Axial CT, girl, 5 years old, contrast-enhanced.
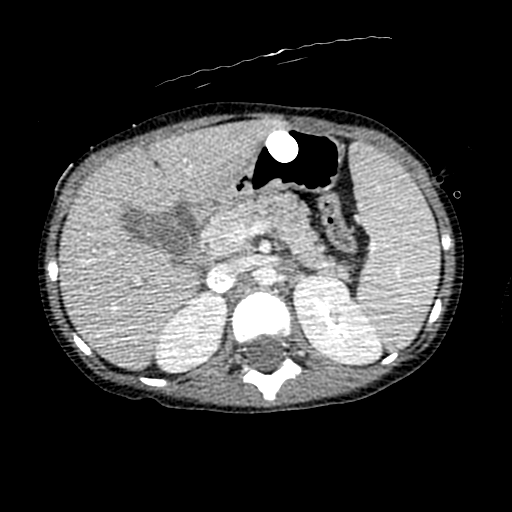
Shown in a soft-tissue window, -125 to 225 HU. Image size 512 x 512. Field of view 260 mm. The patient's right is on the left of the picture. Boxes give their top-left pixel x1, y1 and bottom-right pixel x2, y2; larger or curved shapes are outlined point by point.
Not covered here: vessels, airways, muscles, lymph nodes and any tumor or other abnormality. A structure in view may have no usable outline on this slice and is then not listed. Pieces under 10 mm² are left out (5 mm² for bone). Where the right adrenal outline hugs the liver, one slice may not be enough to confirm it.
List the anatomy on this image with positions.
Vertebral canal: x1=247 y1=339 x2=281 y2=370
Liver: outline [256, 119, 278, 120, 283, 124, 265, 136, 244, 167, 198, 213, 176, 205, 160, 210, 132, 207, 120, 212, 121, 228, 132, 240, 164, 256, 188, 265, 194, 264, 200, 280, 197, 288, 160, 324, 145, 366, 131, 369, 106, 358, 78, 331, 61, 290, 60, 241, 76, 194, 92, 173, 123, 152, 212, 126]
Gallbladder: outline [171, 208, 177, 208, 188, 214, 197, 223, 201, 235, 201, 251, 194, 257, 176, 257, 145, 245, 135, 239, 123, 225, 123, 213, 126, 211, 138, 210, 157, 214]
Spleen: outline [355, 141, 381, 150, 407, 173, 429, 209, 438, 237, 440, 270, 430, 308, 414, 339, 406, 347, 393, 351, 388, 350, 356, 296, 358, 281, 368, 259, 370, 241, 359, 216, 350, 172, 349, 146]
Stomach: outline [287, 128, 327, 134, 340, 143, 341, 168, 331, 187, 322, 191, 291, 188, 246, 203, 221, 205, 220, 193, 251, 165, 268, 137, 277, 130]
Pancreas: outline [280, 195, 292, 196, 303, 202, 324, 247, 335, 263, 334, 266, 304, 263, 292, 252, 279, 225, 262, 215, 253, 219, 230, 243, 215, 245, 206, 238, 207, 223, 220, 212]
Large bowel: outline [333, 191, 336, 192, 339, 196, 340, 212, 355, 245, 356, 252, 354, 254, 347, 253, 337, 248, 330, 241, 324, 229, 320, 216, 318, 197, 321, 194, 328, 194]
Right kidney: outline [202, 292, 218, 294, 226, 304, 226, 319, 219, 344, 212, 355, 200, 365, 179, 373, 166, 372, 158, 366, 155, 359, 159, 336, 171, 318]
Left kidney: outline [313, 275, 334, 278, 349, 289, 351, 300, 367, 318, 379, 340, 382, 353, 376, 361, 366, 365, 343, 365, 330, 359, 310, 343, 296, 312, 293, 291, 302, 278]
Bone: x1=48 y1=263 x2=57 y2=280; x1=74 y1=335 x2=90 y2=354; x1=141 y1=378 x2=165 y2=386; x1=232 y1=292 x2=291 y2=341; outline [287, 359, 289, 359, 297, 365, 300, 371, 294, 377, 287, 378, 284, 380, 274, 394, 273, 399, 271, 400, 266, 399, 264, 397, 264, 394, 258, 389, 256, 385, 243, 380, 243, 377, 251, 369, 264, 375, 271, 375, 277, 371, 283, 365, 283, 362]; x1=382 y1=352 x2=397 y2=363; x1=429 y1=300 x2=440 y2=322; x1=442 y1=236 x2=450 y2=248
Body surface (skin): outline [204, 102, 265, 102, 336, 108, 361, 114, 400, 136, 433, 169, 451, 200, 459, 223, 463, 242, 463, 279, 447, 332, 420, 367, 376, 393, 347, 403, 271, 413, 221, 413, 177, 409, 154, 401, 116, 395, 91, 381, 70, 360, 50, 328, 38, 285, 40, 238, 60, 177, 77, 158, 109, 136, 157, 114]